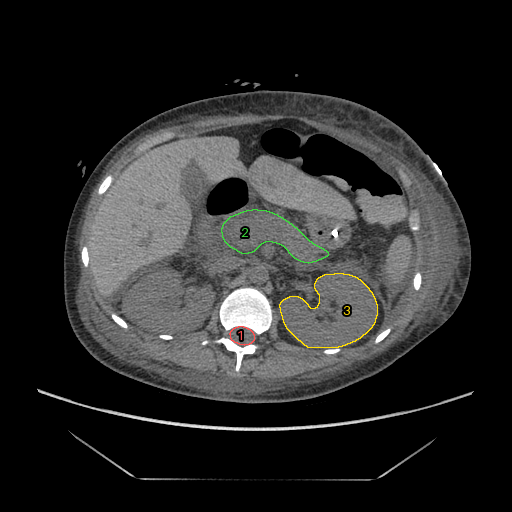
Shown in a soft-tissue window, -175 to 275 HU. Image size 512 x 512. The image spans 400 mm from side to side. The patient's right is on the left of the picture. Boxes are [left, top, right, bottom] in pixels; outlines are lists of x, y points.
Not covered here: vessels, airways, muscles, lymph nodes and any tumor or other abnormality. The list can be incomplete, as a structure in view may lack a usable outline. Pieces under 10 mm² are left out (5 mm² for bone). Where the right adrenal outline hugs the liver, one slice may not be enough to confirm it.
Pediatric CT, axial slice, female aged 15.
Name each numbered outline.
1: vertebral canal
2: pancreas
3: left kidney
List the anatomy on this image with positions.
Liver: outline 204,137 237,140 237,159 246,171 261,155 293,166 342,195 358,218 275,205 237,175 227,175 210,183 196,159 189,157 179,177 179,192 191,213 183,245 168,257 140,265 110,297 103,297 90,260 92,227 102,201 123,172 143,155 167,144
Right kidney: outline 169,267 174,267 181,273 186,286 205,285 215,291 209,313 198,329 182,333 155,333 138,326 122,312 122,298 137,279
Gallbladder: [181, 162, 205, 199]
Duodenum: outline 229,178 241,180 247,186 251,200 241,209 214,220 211,227 210,250 206,254 200,254 192,243 193,228 200,204 212,186
Pancreas: outline 252,209 266,210 282,217 310,241 326,250 328,255 308,263 294,258 282,245 271,241 262,243 254,251 248,253 241,253 230,247 222,237 223,223 230,216
Vertebral canal: [229, 326, 254, 345]
Large bowel: outline 272,126 285,126 307,136 317,131 325,132 379,161 403,187 406,218 387,230 362,216 350,191 343,191 327,177 307,173 294,160 261,151 255,144 256,138
Left kidney: outline 334,273 355,276 369,288 377,304 375,322 360,338 345,345 307,347 286,328 279,304 289,296 298,296 311,308 316,307 319,302 319,295 314,288 316,279 324,274
Stomach: [306, 214, 351, 248]
Spleen: [386, 235, 411, 285]
Bone: [82, 248, 88, 264]; [99, 177, 111, 193]; [113, 315, 126, 327]; [162, 336, 170, 339]; [220, 288, 271, 333]; outline 223,338 229,339 240,347 244,347 251,344 255,347 255,350 252,353 247,353 242,356 240,365 237,369 237,356 233,351 229,350 220,341; [326, 349, 337, 353]; [376, 330, 389, 341]; [414, 274, 421, 288]
Body surface (skin): outline 252,87 333,96 369,108 390,120 437,166 459,207 469,238 469,276 461,300 451,315 379,372 311,399 279,403 216,401 142,383 96,359 77,337 66,309 66,235 72,212 91,171 116,143 147,120 184,104